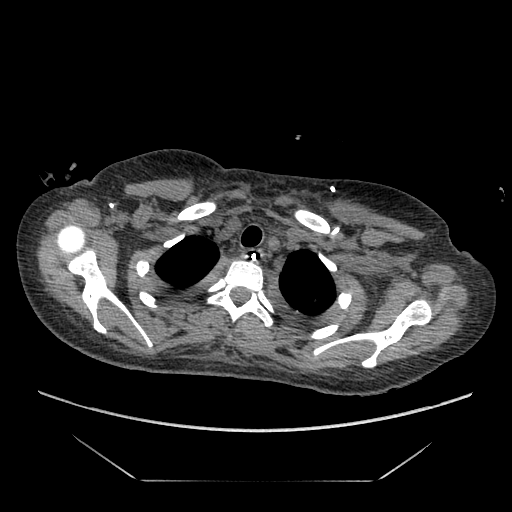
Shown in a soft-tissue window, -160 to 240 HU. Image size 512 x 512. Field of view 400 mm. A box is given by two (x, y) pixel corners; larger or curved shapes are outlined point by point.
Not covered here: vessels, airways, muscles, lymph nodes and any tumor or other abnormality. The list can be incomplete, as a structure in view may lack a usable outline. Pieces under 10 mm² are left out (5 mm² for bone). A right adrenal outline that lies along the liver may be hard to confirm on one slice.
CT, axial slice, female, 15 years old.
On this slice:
| Label | Position |
|---|---|
| Spinal canal | (230, 287)-(249, 304) |
| Right lung | (155, 236)-(219, 287) |
| Left lung | outline (303, 246) (317, 254) (331, 273) (337, 288) (337, 295) (332, 305) (315, 317) (306, 317) (291, 309) (284, 301) (278, 288) (278, 274) (284, 255) (290, 250) |
| Esophagus | (242, 248)-(264, 262) |
| Bones | (58, 226)-(83, 251); outline (89, 250) (95, 255) (97, 266) (105, 280) (106, 287) (125, 307) (131, 317) (144, 332) (150, 344) (148, 344) (129, 316) (111, 300) (104, 296) (100, 297) (97, 302) (96, 316) (105, 331) (101, 332) (95, 328) (94, 317) (82, 298) (85, 279) (81, 275) (74, 273) (69, 269) (69, 264) (72, 260); (136, 261)-(149, 275); (140, 292)-(154, 307); (164, 236)-(182, 247); (178, 202)-(214, 219); outline (234, 262) (250, 262) (260, 269) (261, 291) (271, 305) (271, 310) (268, 312) (271, 319) (269, 325) (266, 325) (260, 317) (251, 311) (247, 311) (233, 319) (223, 306) (209, 302) (208, 299) (215, 293) (211, 291) (210, 288) (227, 275) with a hole (236, 285) (245, 286) (254, 292) (240, 307) (236, 307) (229, 297) (230, 290); outline (300, 210) (311, 212) (324, 219) (329, 226) (329, 231) (327, 233) (322, 233) (315, 231) (301, 223) (296, 217) (296, 213); (313, 325)-(336, 338); outline (417, 300) (421, 300) (428, 305) (431, 311) (430, 318) (425, 323) (412, 324) (407, 327) (397, 341) (386, 346) (377, 354) (374, 365) (370, 367) (363, 365) (363, 362) (371, 357) (376, 350) (376, 343) (370, 339) (351, 339) (331, 345) (317, 354) (314, 353) (314, 351) (320, 346) (337, 340) (348, 338) (356, 334) (367, 334) (386, 330) (410, 304); (320, 255)-(335, 271); (338, 293)-(351, 308) |
| Skin surface | outline (157, 150) (195, 152) (228, 168) (372, 182) (414, 197) (443, 220) (452, 242) (490, 273) (495, 287) (495, 306) (489, 325) (462, 355) (412, 383) (372, 395) (335, 395) (261, 379) (129, 369) (73, 348) (44, 325) (24, 291) (16, 252) (22, 218) (29, 206) (50, 186) (90, 178) (112, 164) |